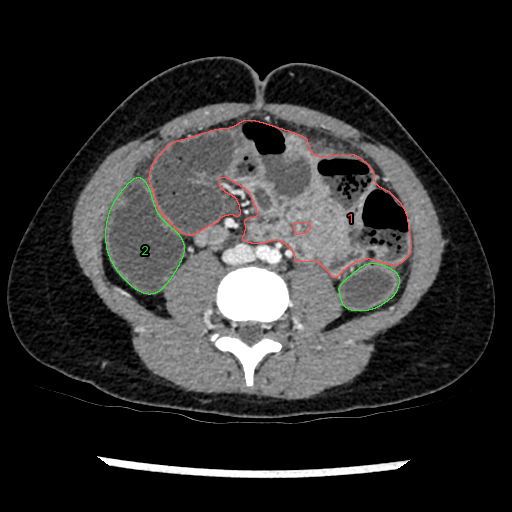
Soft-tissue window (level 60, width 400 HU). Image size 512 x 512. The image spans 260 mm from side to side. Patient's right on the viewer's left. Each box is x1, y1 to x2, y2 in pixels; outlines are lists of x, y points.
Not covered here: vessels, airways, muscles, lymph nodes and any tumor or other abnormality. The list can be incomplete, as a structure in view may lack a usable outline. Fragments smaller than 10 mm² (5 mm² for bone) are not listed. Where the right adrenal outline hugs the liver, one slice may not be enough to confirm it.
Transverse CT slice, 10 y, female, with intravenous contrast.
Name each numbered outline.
1: small bowel
2: large bowel
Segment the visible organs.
Small bowel: outline [243, 120, 255, 120, 299, 134, 307, 139, 315, 155, 354, 154, 365, 161, 373, 171, 375, 182, 389, 191, 405, 210, 410, 235, 408, 256, 397, 265, 363, 259, 332, 277, 315, 261, 294, 260, 289, 247, 279, 240, 264, 243, 244, 241, 244, 220, 255, 216, 256, 208, 248, 192, 225, 177, 219, 179, 219, 185, 236, 198, 240, 214, 225, 215, 192, 235, 177, 230, 156, 204, 148, 179, 152, 163, 174, 141, 228, 128] with a hole [295, 222, 307, 222, 310, 228, 297, 234, 293, 227]; area 63.7 cm². The large bowel is at outline [136, 177, 146, 182, 157, 212, 179, 234, 184, 244, 183, 256, 171, 278, 163, 288, 150, 294, 135, 289, 119, 274, 110, 260, 105, 242, 109, 210, 121, 190]; outline [368, 263, 381, 264, 394, 270, 399, 277, 397, 290, 391, 298, 375, 308, 368, 310, 348, 309, 341, 302, 338, 288, 354, 271]; area 21.5 cm². The bone is at outline [214, 334, 217, 334, 219, 338, 224, 336, 237, 338, 250, 348, 264, 338, 267, 338, 281, 344, 281, 348, 278, 352, 268, 352, 256, 364, 253, 370, 253, 384, 249, 386, 246, 384, 244, 369, 240, 360, 232, 352, 219, 349, 216, 346, 215, 341, 211, 339]; outline [246, 267, 262, 268, 273, 273, 283, 282, 288, 301, 283, 313, 277, 319, 268, 322, 235, 321, 220, 311, 216, 300, 222, 281, 233, 271]. Body surface (skin): outline [215, 56, 237, 59, 259, 71, 287, 64, 313, 64, 350, 78, 387, 107, 444, 176, 479, 238, 494, 291, 494, 319, 487, 344, 477, 361, 455, 382, 430, 395, 384, 407, 277, 419, 232, 418, 116, 399, 44, 365, 22, 345, 8, 312, 8, 277, 20, 241, 56, 179, 107, 116, 138, 87, 176, 65].